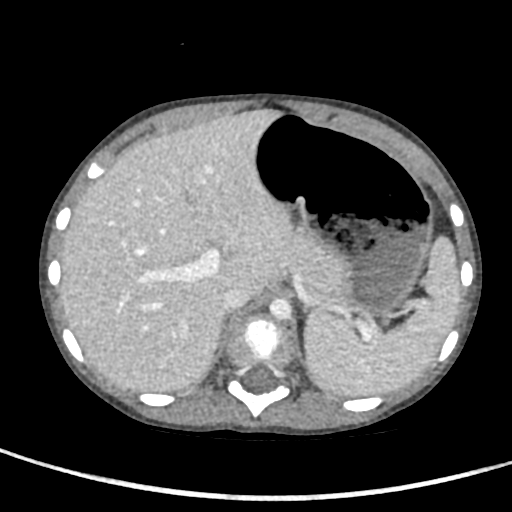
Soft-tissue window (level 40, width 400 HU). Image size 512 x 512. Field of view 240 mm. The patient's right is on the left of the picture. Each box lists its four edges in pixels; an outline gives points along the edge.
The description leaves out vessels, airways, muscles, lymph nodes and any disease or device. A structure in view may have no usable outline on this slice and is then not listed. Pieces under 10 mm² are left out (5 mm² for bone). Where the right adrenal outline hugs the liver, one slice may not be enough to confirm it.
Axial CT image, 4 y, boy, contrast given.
Structures:
| Label | Position |
|---|---|
| Vertebral canal | left=245, top=364, right=273, bottom=390 |
| Liver | outline (262, 109) (279, 110) (281, 113) (267, 121) (255, 137) (253, 172) (262, 192) (288, 211) (292, 224) (285, 256) (276, 275) (256, 294) (238, 288) (230, 288) (223, 294) (224, 316) (215, 354) (205, 371) (189, 384) (171, 391) (152, 392) (130, 389) (111, 381) (99, 373) (85, 356) (63, 301) (64, 247) (78, 203) (87, 190) (132, 148) (206, 122) |
| Spleen | outline (440, 236) (452, 244) (459, 297) (451, 327) (432, 358) (408, 382) (382, 393) (346, 395) (321, 385) (312, 375) (305, 356) (304, 332) (309, 312) (317, 309) (339, 316) (362, 342) (371, 342) (376, 334) (400, 325) (429, 300) (425, 278) (432, 247) |
| Stomach | outline (285, 113) (295, 113) (312, 122) (373, 142) (407, 168) (429, 200) (432, 230) (419, 273) (407, 295) (383, 315) (363, 313) (345, 304) (346, 268) (343, 262) (309, 231) (298, 209) (274, 201) (258, 182) (254, 170) (256, 140) (272, 119) |
| Pancreas | outline (296, 231) (304, 232) (312, 237) (342, 263) (344, 275) (341, 304) (318, 299) (310, 295) (306, 291) (301, 277) (290, 271) (287, 251) (292, 235) |
| Bone | left=48, top=260, right=60, bottom=284; left=56, top=208, right=70, bottom=229; left=63, top=329, right=83, bottom=361; left=88, top=163, right=103, bottom=178; left=140, top=393, right=173, bottom=406; outline (233, 381) (236, 381) (246, 392) (254, 395) (269, 393) (280, 386) (287, 388) (288, 392) (282, 398) (268, 404) (255, 416) (247, 405) (231, 393) (228, 389) (230, 383); left=246, top=320, right=277, bottom=357; left=344, top=397, right=380, bottom=411; left=439, top=331, right=457, bottom=360; left=450, top=205, right=463, bottom=225; left=461, top=262, right=472, bottom=285 |
| Body surface (skin) | outline (241, 93) (331, 98) (359, 104) (389, 116) (413, 132) (435, 154) (469, 209) (481, 256) (481, 291) (467, 339) (449, 370) (434, 387) (382, 421) (328, 435) (222, 431) (189, 435) (159, 431) (122, 413) (88, 388) (69, 367) (52, 336) (40, 297) (40, 246) (48, 214) (77, 166) (113, 129) (142, 110) (177, 99) |